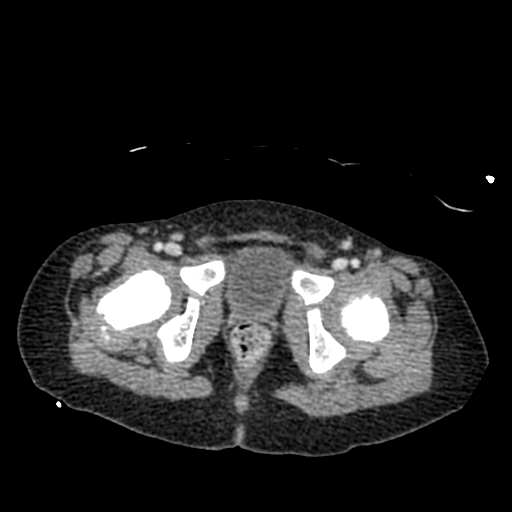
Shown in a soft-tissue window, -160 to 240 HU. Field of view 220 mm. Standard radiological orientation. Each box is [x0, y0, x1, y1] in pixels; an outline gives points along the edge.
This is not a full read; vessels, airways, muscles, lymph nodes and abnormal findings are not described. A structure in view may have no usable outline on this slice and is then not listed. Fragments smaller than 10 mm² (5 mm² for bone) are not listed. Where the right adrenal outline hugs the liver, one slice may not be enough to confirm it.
Axial CT image, 2-year-old boy, with intravenous contrast.
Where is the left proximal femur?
Outline 357,291 365,291 372,294 384,305 388,317 388,332 382,339 376,341 357,340 348,335 340,326 339,307 347,296; 3.8 cm².
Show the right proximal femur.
Outline 145,269 157,272 170,289 170,302 166,311 151,321 114,329 96,311 99,301 106,293 116,288 130,276; 5.7 cm².
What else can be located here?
Urinary bladder: outline 252,246 279,248 291,259 287,287 277,309 270,316 239,313 232,310 227,302 225,287 232,261 241,248; 7.1 cm²
Rectum: outline 244,320 254,320 263,323 268,328 271,336 270,346 266,354 254,368 248,371 241,371 236,366 228,340 228,333 230,329 237,323; 3.2 cm²
Other bones: outline 189,298 196,299 199,302 198,316 193,329 190,351 184,359 172,362 166,358 157,332 165,323 177,315 182,315 186,311; outline 217,260 219,260 223,264 223,278 218,283 206,289 202,295 191,289 183,281 180,275 180,271 182,268 194,267; outline 297,270 332,279 333,286 329,293 317,302 306,304 304,299 292,285 292,277 294,272; outline 315,308 320,312 321,324 323,328 345,350 345,355 340,360 329,369 321,373 315,372 309,364 310,336 307,313 308,311
Skin surface: outline 246,198 274,200 320,212 440,267 464,297 485,345 482,372 464,402 445,417 388,441 333,455 276,455 240,449 197,449 155,439 68,407 35,382 20,352 18,316 32,278 56,247 71,236 93,227 152,220 213,202